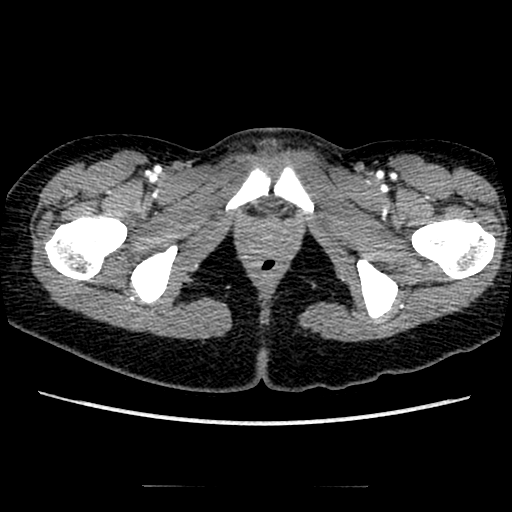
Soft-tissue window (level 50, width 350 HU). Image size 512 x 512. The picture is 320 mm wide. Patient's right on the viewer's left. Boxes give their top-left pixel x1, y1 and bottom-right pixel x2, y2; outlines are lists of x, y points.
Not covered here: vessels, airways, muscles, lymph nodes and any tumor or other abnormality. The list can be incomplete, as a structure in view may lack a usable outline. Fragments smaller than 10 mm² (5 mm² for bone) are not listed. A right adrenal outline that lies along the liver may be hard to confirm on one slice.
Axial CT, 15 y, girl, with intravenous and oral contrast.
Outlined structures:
- Right proximal femur: outline [100, 217, 110, 217, 122, 222, 126, 227, 124, 239, 115, 250, 103, 257, 99, 270, 94, 276, 88, 279, 74, 279, 64, 275, 50, 262, 46, 253, 47, 242, 62, 224, 77, 218]; 14.0 cm²
- Rectum: outline [261, 257, 276, 257, 279, 258, 281, 261, 277, 273, 271, 281, 263, 282, 259, 279, 256, 274, 254, 269, 254, 261]; 2.2 cm²
- Left proximal femur: outline [445, 220, 477, 222, 493, 236, 493, 253, 485, 267, 468, 277, 456, 278, 448, 275, 438, 261, 425, 256, 413, 246, 411, 236, 417, 229]; 13.7 cm²
- Other bones: outline [171, 246, 174, 246, 177, 250, 171, 265, 165, 289, 154, 301, 146, 302, 138, 295, 132, 284, 132, 273, 140, 263, 156, 254, 164, 252]; outline [256, 169, 263, 172, 269, 179, 267, 193, 250, 201, 247, 201, 237, 207, 229, 209, 227, 207, 229, 201, 238, 192, 249, 175]; outline [286, 168, 291, 169, 312, 202, 313, 209, 311, 211, 305, 211, 297, 204, 275, 193, 274, 187, 280, 178, 282, 172]; outline [360, 260, 367, 261, 374, 268, 392, 280, 397, 287, 397, 293, 390, 308, 378, 317, 373, 317, 369, 314, 364, 301, 357, 268, 357, 263]
- Skin surface: outline [259, 127, 296, 128, 346, 147, 382, 140, 447, 140, 487, 156, 497, 173, 510, 214, 510, 297, 496, 335, 476, 349, 426, 369, 390, 375, 346, 389, 291, 393, 258, 385, 233, 393, 198, 393, 162, 387, 110, 371, 32, 337, 13, 325, 1, 297, 1, 214, 12, 187, 36, 161, 62, 144, 98, 134, 137, 134, 188, 148, 204, 148, 236, 132]